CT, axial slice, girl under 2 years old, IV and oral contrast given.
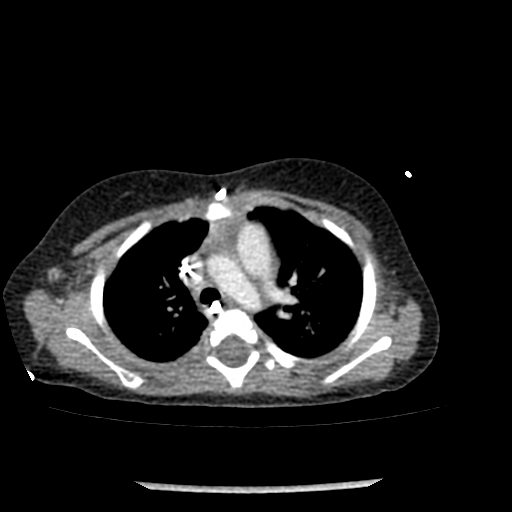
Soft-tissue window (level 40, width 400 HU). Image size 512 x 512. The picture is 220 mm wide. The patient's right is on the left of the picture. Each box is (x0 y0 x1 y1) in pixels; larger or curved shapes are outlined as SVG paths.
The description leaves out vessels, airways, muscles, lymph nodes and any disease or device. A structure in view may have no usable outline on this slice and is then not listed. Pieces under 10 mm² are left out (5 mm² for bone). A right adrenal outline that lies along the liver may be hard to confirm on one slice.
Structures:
| Label | Position |
|---|---|
| Right lung | outline M190 220H200L206 224L207 230L198 246L179 261L177 277L187 290L195 310L204 318L205 325L196 341L179 355L165 360L148 359L133 351L114 331L104 309V288L123 256L141 240L164 224H183Z with a hole M168 305L175 308L182 305V314L173 319L165 309Z |
| Esophagus | (207 298 228 318) |
| Spinal canal | (214 334 248 367) |
| Left lung | outline M264 208L294 212L329 232L350 250L359 266L361 301L357 317L346 336L319 355L299 356L285 351L256 321V316L269 308H273L279 318L289 320L292 314L286 308L298 304L301 299L292 290L297 284L295 275L285 284L278 282L281 259L270 232L257 216Z |
| Bones | outline M69 327H74L82 332L96 350L114 365L135 374L142 381L135 387L125 385L118 373L94 351L83 343L76 339H72L67 335L66 330Z; (90 273 103 324); outline M145 223L149 224L147 230L119 256L117 252L123 243L131 234Z; (207 204 230 220); outline M253 351H256L259 356L245 374L241 385L238 387H233L226 377L207 361L208 357H213L226 367L238 368L243 366L248 361V358Z; outline M235 309L243 312L247 316L252 324L251 328L255 330L257 336L256 340L253 343H250L237 334L230 333L221 339L216 345L213 346L210 342V334L215 328L213 324L214 322L221 318L228 310Z; (266 360 274 369); (268 344 296 367); outline M324 220H327L342 229L349 237L351 244L346 242L326 227L323 222Z; outline M384 336H387L391 340L389 346L386 349L370 354L332 381L327 382L325 380L342 367L366 352Z; outline M369 261L373 270L375 282L374 307L366 328L360 336L355 341L352 342V339L356 334V327L359 321L362 307L364 295V270Z |
| Skin surface | outline M294 157L324 160L354 172L381 195L391 210L429 289L438 317L435 352L414 379L391 391L341 403L226 408L110 400L46 383L28 370L2 304L1 291L21 260L78 195L106 178L125 172L163 169L217 173Z |